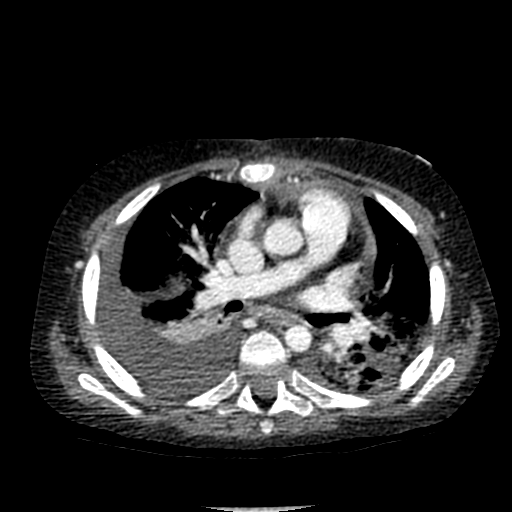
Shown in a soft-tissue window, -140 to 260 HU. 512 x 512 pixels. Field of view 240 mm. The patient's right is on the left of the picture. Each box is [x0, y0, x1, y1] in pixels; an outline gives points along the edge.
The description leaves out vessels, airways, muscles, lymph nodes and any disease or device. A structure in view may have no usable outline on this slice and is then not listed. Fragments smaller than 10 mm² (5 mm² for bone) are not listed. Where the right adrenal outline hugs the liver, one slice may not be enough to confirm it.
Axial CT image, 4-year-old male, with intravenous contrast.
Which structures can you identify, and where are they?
Spinal canal: outline 263,376 272,378 276,383 277,391 272,398 261,399 258,398 253,392 252,385 254,381 257,378
Right lung: outline 196,176 240,184 256,192 257,197 215,234 206,234 195,224 189,228 187,237 179,246 198,267 193,278 178,273 169,276 155,289 146,291 125,285 120,270 125,241 134,222 158,194; outline 184,292 191,292 192,296 191,305 187,309 186,314 182,317 163,321 153,318 144,313 144,311 153,303 171,300
Left lung: outline 366,197 379,203 416,239 427,262 429,318 423,331 411,343 399,341 381,319 364,311 376,254 375,239 363,208
Heart: outline 306,185 331,187 348,194 365,215 374,245 373,264 363,286 346,301 319,309 299,308 258,297 236,276 226,253 229,233 243,213 271,194
Esophagus: outline 259,304 271,304 283,308 290,315 290,321 286,323 276,323 258,316 254,312 254,308
Bones: outline 81,374 87,374 94,378 102,385 107,392 109,392 127,405 137,410 138,412 134,414 129,413 123,407 104,395 95,393 83,387 78,379 78,377; outline 94,255 97,257 99,263 99,278 93,312 93,320 90,321 86,315 86,311 84,308 82,286 86,267; outline 97,346 110,355 133,378 141,395 130,394 119,387 112,380 98,360 96,354; outline 156,185 158,186 157,190 136,212 123,221 118,222 116,220 122,210 130,202 147,188; outline 232,373 235,375 236,387 228,397 220,399 214,405 207,407 203,407 201,405 192,405 190,403 193,399 218,386; [218, 408, 227, 413]; [238, 387, 255, 410]; outline 256,164 270,164 273,167 273,172 268,178 262,181 250,181 241,175 241,171 244,167; outline 261,332 273,336 280,343 285,351 285,354 282,359 278,358 270,363 259,364 246,362 241,358 242,347 246,341 251,336; [261, 420, 274, 432]; outline 280,381 283,383 285,389 288,392 297,397 303,398 310,403 311,410 309,413 300,416 289,409 272,411 272,407 278,396 278,383; outline 294,371 323,388 342,394 348,394 365,400 366,402 365,404 357,407 322,407 298,390 292,384 292,373; outline 378,194 392,201 409,216 416,228 416,231 414,233 402,224 378,200; outline 429,346 432,349 432,354 422,374 406,389 402,389 402,375 404,371; outline 447,358 453,359 452,370 444,378 433,385 418,401 414,402 412,400 419,394 419,392 433,373 440,364; outline 434,266 438,267 441,271 445,289 443,308 439,320 437,322 434,322 431,308 430,271
Skin surface: outline 297,136 350,137 401,148 429,163 457,196 473,233 498,321 497,336 487,363 463,403 445,419 403,433 260,450 189,449 131,439 77,423 52,407 32,374 30,340 48,240 58,216 77,188 111,160 157,142 186,138